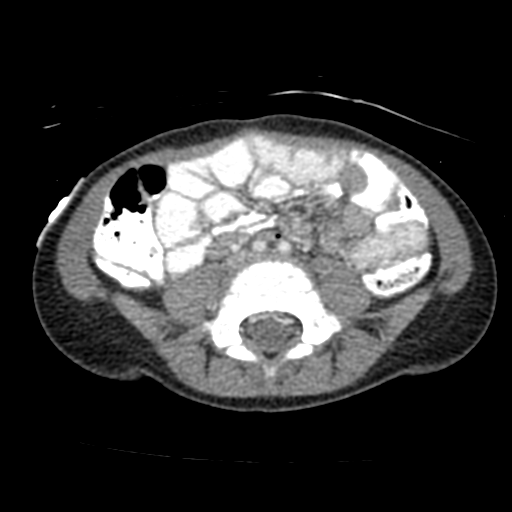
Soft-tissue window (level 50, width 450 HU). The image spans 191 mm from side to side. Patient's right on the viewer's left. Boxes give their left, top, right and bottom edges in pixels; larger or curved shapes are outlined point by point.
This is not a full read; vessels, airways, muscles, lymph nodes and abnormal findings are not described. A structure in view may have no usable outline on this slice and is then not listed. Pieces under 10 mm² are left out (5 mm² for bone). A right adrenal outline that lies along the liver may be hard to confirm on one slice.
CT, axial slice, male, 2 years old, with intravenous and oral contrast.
Structures:
[{"structure": "large intestine", "location": ["outline (139, 162) (160, 162) (167, 168) (167, 188) (151, 205) (153, 232) (164, 253) (164, 273) (159, 285) (129, 291) (95, 264) (92, 241) (108, 186) (122, 170)", "outline (285, 215) (299, 216) (311, 221) (313, 223) (312, 230) (305, 235) (279, 239) (274, 241) (266, 241) (257, 237) (257, 234) (263, 230) (274, 229) (279, 219)", "outline (427, 251) (432, 253) (432, 260) (426, 274) (418, 284) (402, 293) (381, 299) (369, 291) (362, 281) (362, 274) (371, 272) (390, 259) (402, 259)", "outline (400, 180) (416, 196) (422, 205) (427, 215) (428, 227) (426, 229) (416, 223) (407, 223) (395, 227) (389, 235) (379, 234) (374, 229) (374, 219) (378, 214) (393, 210) (399, 205) (397, 186)"], "area": "16.3 cm²"},
{"structure": "small intestine", "location": ["outline (253, 131) (289, 144) (333, 150) (360, 149) (377, 156) (399, 178) (395, 185) (397, 205) (373, 216) (373, 232) (377, 236) (389, 237) (398, 227) (416, 225) (429, 232) (429, 247) (403, 256) (388, 257) (371, 269) (359, 271) (318, 249) (318, 225) (313, 218) (300, 213) (281, 212) (271, 227) (258, 230) (235, 251) (208, 261) (177, 280) (170, 280) (166, 271) (165, 248) (153, 223) (154, 202) (169, 187) (168, 163) (179, 158) (204, 156)"], "area": "34.0 cm²"},
{"structure": "bones", "location": ["outline (265, 260) (287, 262) (300, 268) (311, 282) (325, 312) (333, 315) (339, 323) (339, 329) (321, 343) (313, 344) (307, 355) (286, 357) (292, 348) (303, 342) (302, 322) (288, 311) (261, 311) (246, 316) (240, 322) (238, 333) (241, 343) (255, 356) (255, 360) (238, 359) (227, 354) (227, 347) (218, 347) (205, 325) (218, 316) (222, 301) (238, 274) (244, 268)"]},
{"structure": "skin surface", "location": ["outline (278, 113) (328, 118) (365, 130) (424, 163) (460, 196) (487, 238) (496, 270) (493, 313) (477, 344) (457, 362) (438, 371) (392, 381) (325, 405) (268, 413) (221, 409) (186, 399) (150, 383) (96, 375) (60, 352) (38, 317) (32, 278) (42, 229) (69, 190) (102, 163) (164, 131) (207, 119)"]}]